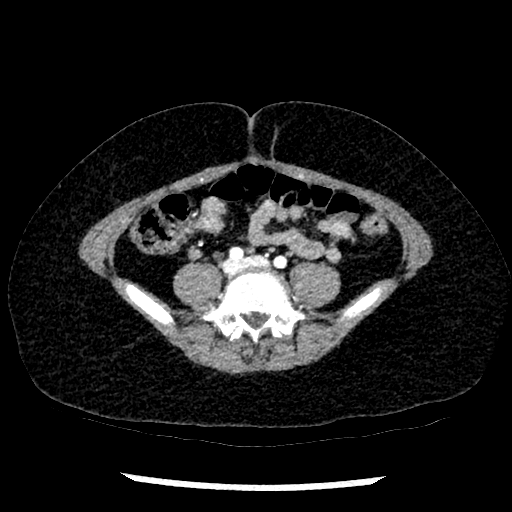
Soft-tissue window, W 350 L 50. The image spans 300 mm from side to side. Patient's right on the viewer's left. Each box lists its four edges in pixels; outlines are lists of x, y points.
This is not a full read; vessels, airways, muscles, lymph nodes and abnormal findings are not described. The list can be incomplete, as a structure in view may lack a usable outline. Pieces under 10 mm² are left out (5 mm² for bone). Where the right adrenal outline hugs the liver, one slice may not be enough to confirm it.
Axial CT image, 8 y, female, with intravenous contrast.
Outlined structures:
The small intestine is at outline (246, 162) (266, 164) (301, 180) (337, 188) (359, 198) (361, 211) (353, 227) (355, 235) (341, 248) (339, 263) (330, 263) (323, 257) (299, 256) (278, 244) (252, 246) (249, 242) (249, 216) (262, 201) (259, 196) (247, 195) (231, 205) (220, 232) (216, 234) (194, 228) (209, 186). Large intestine: outline (178, 191) (184, 192) (191, 201) (193, 230) (189, 239) (179, 250) (172, 253) (149, 255) (141, 252) (130, 237) (130, 224) (152, 202) (161, 196); outline (373, 211) (381, 213) (387, 219) (389, 231) (386, 234) (377, 237) (366, 237) (361, 232) (359, 223) (365, 214). Skeleton at outline (128, 285) (132, 285) (137, 288) (161, 306) (168, 313) (171, 318) (171, 321) (163, 323) (151, 316) (136, 304) (130, 298) (126, 291); outline (248, 273) (267, 274) (274, 278) (283, 287) (291, 308) (303, 315) (303, 318) (293, 323) (290, 333) (282, 333) (280, 337) (275, 336) (270, 327) (263, 327) (270, 314) (260, 311) (251, 310) (239, 314) (251, 328) (260, 329) (256, 340) (244, 329) (239, 337) (230, 339) (231, 335) (226, 335) (212, 319) (204, 318) (212, 309) (216, 310) (220, 306) (230, 284); outline (376, 288) (379, 288) (379, 294) (370, 305) (355, 315) (349, 316) (344, 314) (356, 302). Outer skin contour: outline (287, 101) (308, 101) (345, 108) (388, 127) (426, 156) (484, 221) (510, 267) (510, 298) (487, 363) (476, 382) (465, 392) (445, 401) (316, 427) (198, 427) (115, 421) (72, 409) (47, 396) (33, 380) (20, 353) (8, 306) (8, 281) (22, 234) (48, 194) (105, 140) (150, 114) (200, 102) (220, 102) (256, 110).